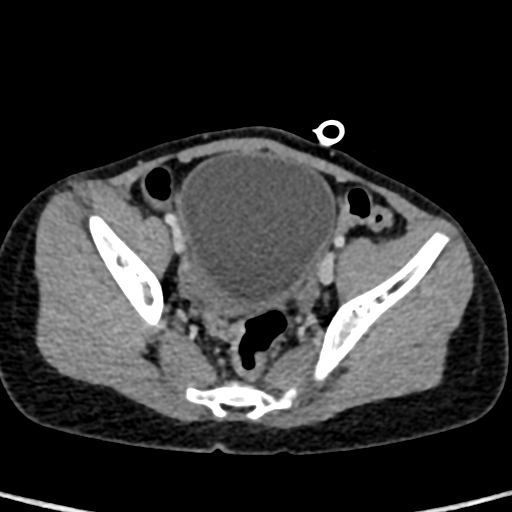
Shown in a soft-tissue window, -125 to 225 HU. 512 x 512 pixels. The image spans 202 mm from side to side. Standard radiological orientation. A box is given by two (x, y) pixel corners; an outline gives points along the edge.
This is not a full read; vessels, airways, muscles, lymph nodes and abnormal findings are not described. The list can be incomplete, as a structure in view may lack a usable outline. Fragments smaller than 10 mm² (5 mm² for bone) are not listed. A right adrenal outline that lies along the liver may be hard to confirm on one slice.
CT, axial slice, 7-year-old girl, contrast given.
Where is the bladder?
Outline (231, 153) (276, 155) (307, 166) (327, 183) (335, 206) (331, 234) (299, 283) (276, 301) (253, 308) (226, 301) (204, 281) (192, 257) (178, 212) (178, 194) (187, 176) (206, 160); area 29.1 cm².
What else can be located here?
- Small bowel: (141, 165)-(173, 210); area 1.9 cm²
- Gonads: (179, 262)-(198, 297); (296, 281)-(317, 309); area 1.6 cm²
- Large bowel: outline (206, 295) (214, 296) (218, 300) (220, 305) (220, 315) (223, 319) (230, 323) (235, 322) (237, 324) (235, 338) (231, 343) (227, 343) (220, 337) (213, 336) (208, 332) (206, 324) (202, 317) (202, 310) (205, 304); (336, 186)-(392, 234); area 4.2 cm²
- Uterus with cervix: (224, 306)-(247, 315)
- Rectum: outline (276, 306) (282, 308) (286, 313) (289, 326) (267, 353) (263, 370) (257, 380) (253, 382) (247, 381) (236, 372) (231, 359) (231, 350) (238, 335) (238, 324) (240, 320) (254, 312); area 4.3 cm²
- Bone: outline (93, 216) (99, 217) (143, 262) (158, 281) (162, 294) (162, 309) (155, 324) (148, 323) (140, 315) (105, 264) (90, 230) (90, 218); outline (233, 385) (262, 392) (271, 397) (275, 402) (279, 402) (290, 390) (294, 390) (295, 392) (289, 398) (290, 404) (287, 407) (268, 410) (256, 418) (248, 416) (248, 414) (256, 408) (254, 404) (235, 405) (220, 402) (218, 405) (225, 414) (223, 416) (218, 416) (209, 406) (192, 401) (186, 396) (189, 388) (193, 388) (200, 392) (207, 392) (217, 388) (231, 387); outline (436, 233) (448, 239) (422, 277) (368, 326) (325, 376) (318, 378) (316, 367) (324, 338) (338, 310) (350, 300) (397, 273)
- Body surface (skin): outline (236, 126) (271, 126) (310, 142) (323, 143) (420, 192) (459, 223) (485, 261) (510, 309) (507, 321) (509, 365) (505, 388) (486, 413) (462, 427) (391, 445) (323, 455) (250, 457) (146, 449) (64, 433) (35, 423) (1, 393) (4, 389) (0, 383) (0, 248) (22, 208) (41, 190) (71, 174) (175, 138)